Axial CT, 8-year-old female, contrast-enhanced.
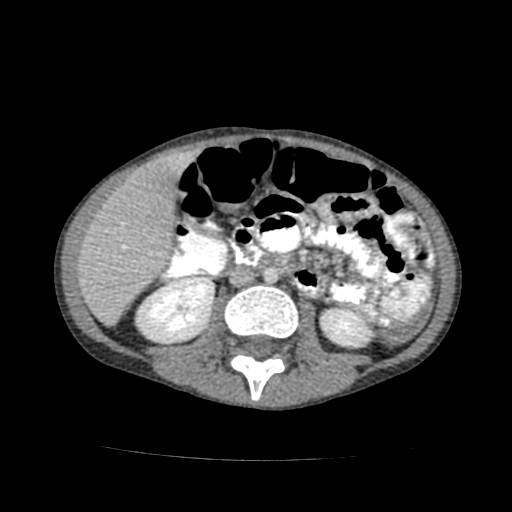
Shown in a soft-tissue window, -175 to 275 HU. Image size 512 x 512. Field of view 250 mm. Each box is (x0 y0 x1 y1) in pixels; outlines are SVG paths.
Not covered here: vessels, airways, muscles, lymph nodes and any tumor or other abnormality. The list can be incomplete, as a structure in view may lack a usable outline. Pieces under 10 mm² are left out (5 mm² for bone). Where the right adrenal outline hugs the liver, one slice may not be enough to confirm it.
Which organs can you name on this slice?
Liver, small intestine, large intestine, right kidney and left kidney.
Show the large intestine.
Outline M260 135L299 142L378 168L389 176V180L371 193L338 194L313 207L285 194L271 181L262 179L257 193L247 204L218 217L229 247V262L221 275L182 274L155 284L172 252L175 185L182 171L205 146Z; outline M430 299L433 300V307L427 323L419 334L412 340L401 345H389L383 343L377 338V334L385 325L392 326L411 321L421 311Z.
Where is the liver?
Outline M186 150H196V153L173 184L171 239L165 262L156 276L125 304L116 322L105 324L89 309L80 286L78 262L86 229L114 192L138 168L162 156Z.
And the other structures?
Small intestine: outline M390 185L399 191L425 225L435 255L431 294L408 319L377 324L353 307L304 299L293 285L294 271L303 260L298 253L264 256L251 265L234 260L228 231L264 194L275 192L316 209L337 197H366Z
Right kidney: outline M186 277L207 278L215 285L213 307L205 327L198 334L183 341L161 343L149 340L134 325L138 307L147 296L161 286Z
Left kidney: (320 307 372 347)
Skeleton: outline M255 286L273 287L289 297L297 315V325L289 335L285 337H275L265 333L242 335L234 333L230 329L224 316L228 302L240 292Z; outline M238 355L250 357L256 362H264L268 359H280L284 365L282 371L273 373L268 378L261 390L258 399L256 400L252 399L251 397L250 385L246 376L241 371L235 369L231 364L232 360Z
Outer skin contour: outline M223 127L256 132L301 131L339 140L401 174L431 200L455 243L461 269V289L457 309L446 334L423 361L395 377L337 399L296 409L261 410L209 401L126 373L97 360L80 345L64 320L54 285L56 247L69 215L95 184L130 159L178 136Z